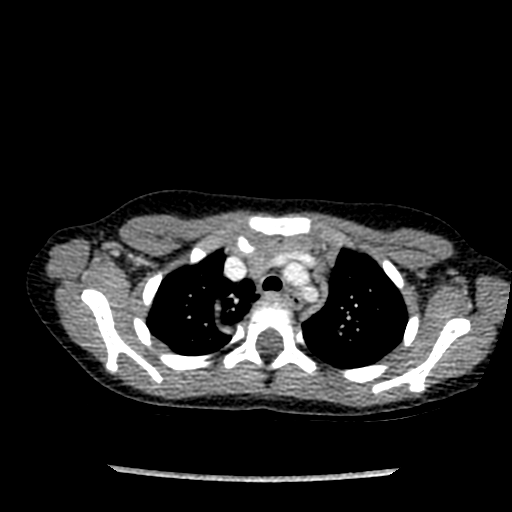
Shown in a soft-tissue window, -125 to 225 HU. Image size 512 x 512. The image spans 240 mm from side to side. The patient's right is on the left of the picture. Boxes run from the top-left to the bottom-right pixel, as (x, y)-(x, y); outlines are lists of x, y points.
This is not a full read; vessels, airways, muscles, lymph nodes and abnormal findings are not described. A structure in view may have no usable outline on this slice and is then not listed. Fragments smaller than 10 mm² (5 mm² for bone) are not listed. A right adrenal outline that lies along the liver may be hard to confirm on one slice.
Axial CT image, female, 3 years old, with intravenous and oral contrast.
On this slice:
- Right lung: outline (215, 252) (224, 256) (223, 276) (235, 284) (251, 281) (256, 297) (241, 318) (232, 322) (222, 321) (221, 303) (216, 300) (213, 305) (215, 324) (229, 340) (209, 353) (178, 353) (148, 327) (154, 299) (169, 274) (198, 264)
- Vertebral canal: outline (268, 327) (275, 329) (282, 338) (284, 343) (282, 351) (274, 357) (264, 357) (260, 355) (254, 348) (256, 337) (260, 332)
- Esophagus: (282, 287)-(303, 310)
- Left lung: outline (342, 250) (374, 261) (398, 291) (407, 315) (401, 339) (393, 348) (371, 363) (350, 368) (329, 363) (316, 355) (308, 347) (302, 329) (303, 323) (325, 305) (330, 278)
- Bone: outline (86, 289) (98, 291) (104, 296) (112, 315) (113, 328) (119, 338) (156, 370) (162, 378) (159, 382) (156, 381) (145, 368) (124, 351) (119, 351) (117, 353) (115, 362) (117, 368) (115, 370) (109, 369) (106, 366) (108, 360) (106, 344) (100, 333) (93, 312) (81, 298) (83, 291); (134, 318)-(150, 345); (143, 275)-(161, 304); outline (166, 354) (201, 357) (201, 361) (205, 365) (193, 369) (177, 370) (170, 367) (163, 361) (162, 356); (191, 248)-(205, 261); outline (263, 308) (278, 309) (288, 313) (294, 345) (314, 363) (314, 370) (310, 373) (292, 362) (278, 367) (274, 366) (275, 360) (284, 350) (284, 342) (283, 336) (271, 326) (260, 331) (256, 337) (255, 349) (260, 360) (258, 363) (249, 359) (243, 359) (232, 367) (227, 368) (225, 366) (224, 360) (226, 356) (246, 341) (249, 321) (257, 311); (233, 326)-(243, 341); (238, 237)-(252, 252); outline (253, 217) (273, 219) (306, 218) (309, 220) (309, 227) (306, 232) (291, 235) (284, 235) (281, 233) (266, 234) (251, 226) (250, 220); (296, 332)-(304, 341); (346, 365)-(384, 382); outline (456, 318) (466, 319) (470, 324) (470, 328) (464, 334) (458, 336) (435, 362) (424, 378) (424, 388) (422, 390) (411, 390) (411, 384) (408, 381) (383, 389) (376, 393) (372, 390) (376, 384) (402, 376) (421, 365) (429, 357) (444, 326) (450, 320); (383, 261)-(403, 287); (404, 317)-(418, 345)
- Body surface (skin): outline (168, 189) (385, 202) (415, 208) (443, 220) (475, 248) (510, 269) (510, 303) (481, 374) (469, 388) (446, 399) (400, 411) (350, 417) (263, 410) (178, 409) (141, 403) (111, 391) (92, 378) (41, 321) (28, 296) (28, 269) (40, 248) (56, 232) (95, 220) (144, 194)